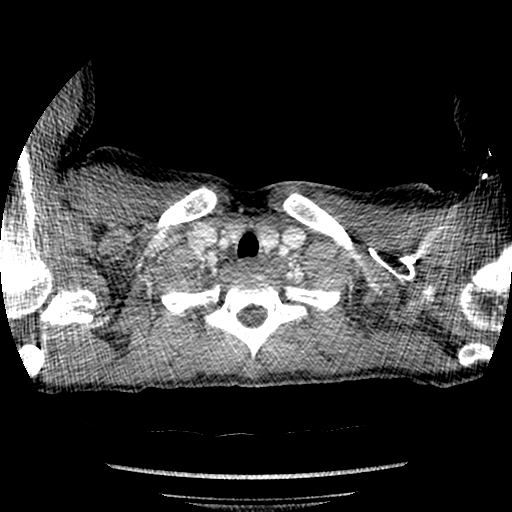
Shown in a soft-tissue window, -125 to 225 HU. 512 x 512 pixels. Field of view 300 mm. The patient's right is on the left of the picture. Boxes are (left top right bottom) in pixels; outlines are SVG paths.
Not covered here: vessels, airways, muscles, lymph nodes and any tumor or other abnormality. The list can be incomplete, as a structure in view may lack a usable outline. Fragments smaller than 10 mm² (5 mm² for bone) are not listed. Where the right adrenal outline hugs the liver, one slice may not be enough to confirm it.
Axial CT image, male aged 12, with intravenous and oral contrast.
Anatomy:
[{"structure": "spinal canal", "location": ["outline M249 304H256L262 306L266 308L268 312L262 324L255 328H249L244 326L236 317L237 313Z"]},
{"structure": "esophagus", "location": ["(242 256 266 267)"]},
{"structure": "bones", "location": ["outline M24 151L27 154L30 195L35 211L32 239L40 260L49 271L51 287L42 303L33 311L10 317L7 313V294L2 283L0 246L8 193Z", "outline M27 344L34 345L38 349L44 351V361L38 371L34 374L29 372L27 369L25 365V360L19 351L23 346Z", "outline M78 289L87 290L95 297L96 304L93 308H86L81 304L74 305L72 308L75 311L91 315L92 319L87 324L83 322L80 323L73 321L60 325L57 323L51 324L48 321L41 319L42 313L48 307L54 297L58 294H61L62 291L76 292Z", "outline M203 188L211 191L215 195V203L207 213H205L201 217L189 221L170 224L167 228H165L164 226H158L160 218L166 210L192 192Z", "outline M216 286L219 287V292L216 301L210 299L204 304L199 303L195 305H190L179 313H174L170 311L162 301V296L174 291L194 294L212 290Z", "outline M233 287L240 291L257 289L260 292L262 289L271 287L277 293L282 304L302 306L305 313L281 323L252 355L249 347L239 338L221 328L212 326L206 320L207 316L221 308L227 293Z with a hole M250 302L264 306L268 312L265 321L259 327L251 329L244 327L235 315Z", "outline M292 194H297L308 199L331 216L347 234L352 248L347 249L343 245L339 244L330 234L320 229L311 227L286 211L284 208L285 202Z", "outline M288 287L310 291H336L339 292V298L331 307L324 310L309 303L289 297L287 295Z", "outline M470 344H479L486 346L490 350V355L488 358H476L467 364L461 363L459 357L460 351L465 346H468Z", "outline M510 247L511 265L508 273L509 284L505 317L499 331L489 333L486 330L485 332L472 325L464 315L460 303L461 294L466 286L473 281V277L479 270L488 264L496 262L504 250Z"]},
{"structure": "skin surface", "location": ["outline M82 71L92 76L95 93L93 118L84 140L87 148H123L167 166L213 174L245 188L303 180L362 190L409 182L441 190L454 189L465 177L464 156L456 124V115L464 113L487 149L510 213V299L504 313L506 317L481 373L470 381L449 387L422 385L402 379L67 394H52L38 387L22 360L1 300V212L20 155L38 121L67 83Z"]}]